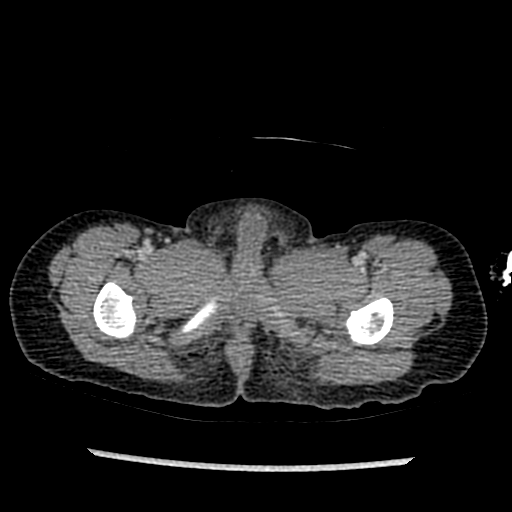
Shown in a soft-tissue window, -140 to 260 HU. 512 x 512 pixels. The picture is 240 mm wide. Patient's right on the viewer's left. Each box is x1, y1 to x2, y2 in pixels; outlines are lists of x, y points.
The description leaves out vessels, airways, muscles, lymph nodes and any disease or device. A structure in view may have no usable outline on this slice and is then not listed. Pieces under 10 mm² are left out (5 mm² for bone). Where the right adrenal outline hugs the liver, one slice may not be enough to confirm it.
Pediatric CT, axial slice, male, 2 years old, IV and oral contrast given.
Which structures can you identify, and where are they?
- Right proximal femur: x1=93 y1=282 x2=135 y2=336
- Left proximal femur: x1=347 y1=298 x2=392 y2=343
- Other bones: x1=185 y1=303 x2=213 y2=331
- Outer skin contour: outline [240, 197, 264, 198, 291, 208, 312, 226, 312, 233, 317, 238, 367, 222, 399, 219, 427, 222, 449, 232, 460, 242, 472, 262, 486, 308, 485, 338, 470, 367, 453, 381, 425, 389, 407, 401, 394, 404, 367, 403, 348, 409, 321, 409, 239, 402, 210, 408, 158, 401, 65, 380, 43, 371, 24, 354, 11, 320, 10, 288, 27, 250, 52, 226, 79, 212, 109, 209, 181, 227, 187, 216, 199, 207]